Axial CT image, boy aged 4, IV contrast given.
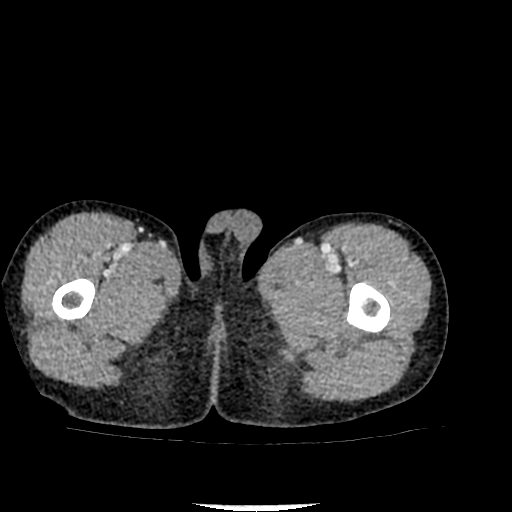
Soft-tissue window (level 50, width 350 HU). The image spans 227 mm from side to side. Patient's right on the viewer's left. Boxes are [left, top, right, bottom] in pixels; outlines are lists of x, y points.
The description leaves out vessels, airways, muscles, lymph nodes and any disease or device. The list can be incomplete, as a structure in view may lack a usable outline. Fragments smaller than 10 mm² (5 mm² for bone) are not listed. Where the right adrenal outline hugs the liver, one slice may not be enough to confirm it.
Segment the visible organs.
- Gonad (testis): outline 225,210 229,210 231,212 232,218 240,210 247,210 255,214 261,223 261,228 256,237 248,242 239,241 235,237 231,229 231,221 220,232 207,231 206,229 211,218 218,212
- Bones: outline 80,278 90,281 94,286 94,297 90,308 80,318 61,318 53,309 53,296 56,290 64,284; outline 357,283 365,283 371,286 388,302 390,308 390,318 388,322 378,331 364,330 351,324 347,320 349,294 352,287
- Skin surface: outline 79,200 112,202 150,214 168,226 187,250 194,247 214,215 235,206 249,207 261,216 264,224 255,249 256,256 297,227 322,216 371,212 397,218 423,237 443,274 448,321 439,363 427,383 410,398 342,423 274,428 208,417 176,429 142,430 77,419 51,401 32,378 1,302 1,273 25,233 40,217 58,206